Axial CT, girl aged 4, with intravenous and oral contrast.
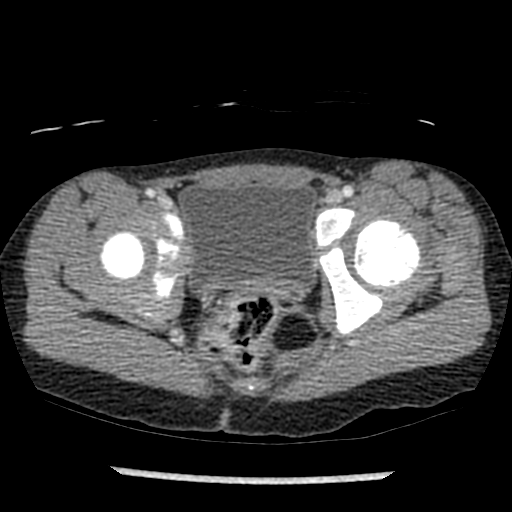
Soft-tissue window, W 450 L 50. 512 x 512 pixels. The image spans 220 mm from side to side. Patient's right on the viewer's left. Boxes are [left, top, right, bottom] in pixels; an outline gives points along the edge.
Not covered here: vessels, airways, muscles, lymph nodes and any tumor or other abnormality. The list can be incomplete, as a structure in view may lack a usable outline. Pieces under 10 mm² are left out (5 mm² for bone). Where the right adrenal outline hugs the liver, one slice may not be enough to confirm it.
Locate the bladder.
Outline 256,184 306,187 316,193 311,285 301,287 287,281 253,280 219,287 205,295 196,293 191,286 190,241 180,212 182,190 199,186 233,188.
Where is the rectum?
Outline 244,292 268,294 279,301 277,316 267,335 263,363 260,370 253,375 240,375 227,368 210,351 206,339 210,318 219,302 230,294.
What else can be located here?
Head of the right femur: [101, 232, 144, 278]
Head of the left femur: outline 378,220 399,224 412,236 419,250 415,269 405,280 395,286 372,285 356,271 355,250 358,235 369,224
Remaining bones: [154, 273, 173, 298]; [157, 239, 177, 253]; [165, 214, 182, 237]; [316, 208, 354, 246]; outline 334,247 338,247 341,250 350,276 368,293 378,295 382,301 378,312 346,333 342,333 337,327 332,286 319,259
Body surface (skin): outline 270,147 417,160 455,172 479,191 510,244 511,271 507,299 510,303 488,361 475,383 437,405 378,411 336,431 307,437 254,437 159,429 103,415 44,391 23,361 1,303 4,299 1,244 29,209 55,186 95,168